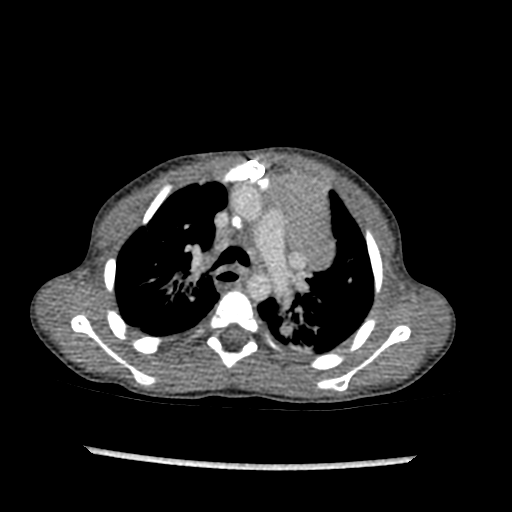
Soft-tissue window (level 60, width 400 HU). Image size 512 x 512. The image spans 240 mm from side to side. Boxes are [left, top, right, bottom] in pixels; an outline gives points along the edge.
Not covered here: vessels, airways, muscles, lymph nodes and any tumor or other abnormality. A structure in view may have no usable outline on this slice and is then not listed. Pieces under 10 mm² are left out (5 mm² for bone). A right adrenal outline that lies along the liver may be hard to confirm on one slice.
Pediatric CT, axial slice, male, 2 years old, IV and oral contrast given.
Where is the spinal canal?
At [221, 324, 246, 346].
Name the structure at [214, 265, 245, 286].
Esophagus.
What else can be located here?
- Right lung: outline 212,183 225,189 225,205 213,215 210,243 205,248 197,241 186,243 183,252 189,256 188,266 175,269 157,290 163,293 165,306 172,307 179,297 184,303 193,304 201,292 199,282 209,279 217,299 197,322 185,329 155,335 140,325 130,324 122,315 116,295 116,266 122,248 142,228 151,234 150,221 174,193 189,186
- Left lung: [258, 300, 275, 320]; [300, 330, 314, 341]; outline 333,194 359,230 365,244 371,271 371,303 349,334 328,349 321,349 318,332 323,326 307,319 316,314 308,307 308,301 313,300 320,308 326,303 313,290 311,281 328,271 338,257 338,237 334,233 332,221
- Bones: outline 78,315 82,315 85,317 92,331 99,340 112,352 129,366 133,367 142,374 153,378 153,381 150,384 140,383 134,377 134,374 127,366 110,355 97,341 84,332 75,331 71,326 71,321 74,317; [104, 260, 115, 289]; [108, 312, 124, 338]; [134, 336, 157, 353]; outline 166,186 169,186 169,191 152,215 145,222 143,218 148,208 157,195; outline 211,337 214,337 218,340 221,346 221,350 227,354 238,354 249,342 253,342 256,345 256,349 235,361 232,365 228,367 223,362 220,355 208,344 208,340; [211, 291, 257, 331]; [225, 158, 265, 180]; [313, 354, 340, 369]; outline 400,325 405,325 410,330 408,338 403,341 392,343 384,348 371,361 362,366 361,368 357,369 350,377 347,382 347,387 345,389 339,390 332,387 321,388 318,386 318,383 321,381 341,377 360,366 381,347 391,333; [352, 320, 373, 349]; outline 368,234 374,240 381,260 382,280 378,290 376,288 375,276 367,246 366,236
- Skin surface: outline 276,146 313,150 340,161 362,177 386,203 399,229 408,269 418,280 438,292 453,314 451,342 428,371 393,393 340,403 295,404 235,398 168,399 88,380 68,368 48,349 32,323 33,299 44,284 80,261 88,246 96,216 114,193 151,168 179,156